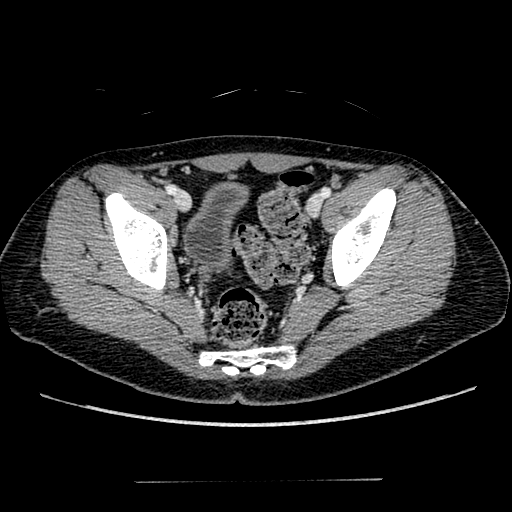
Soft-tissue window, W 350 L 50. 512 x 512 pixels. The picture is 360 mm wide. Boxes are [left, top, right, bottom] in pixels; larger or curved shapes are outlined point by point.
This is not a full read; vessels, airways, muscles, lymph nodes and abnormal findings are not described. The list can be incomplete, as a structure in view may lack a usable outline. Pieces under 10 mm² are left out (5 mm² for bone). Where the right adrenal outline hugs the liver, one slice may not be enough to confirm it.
CT, axial slice, boy aged 15, with intravenous and oral contrast.
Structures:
| Organ or tissue | Where |
|---|---|
| Bladder | outline 224,181 243,184 248,188 249,196 229,226 230,260 228,264 211,266 197,261 184,250 182,236 205,192 212,185 |
| Rectum | outline 232,286 250,288 263,299 267,307 267,320 262,333 254,341 242,347 221,346 214,342 209,334 209,316 212,304 221,292 |
| Large bowel | outline 292,169 312,172 317,180 298,198 308,218 307,240 313,258 301,278 294,283 263,290 236,271 237,259 231,236 240,222 260,226 256,209 258,195 275,184 279,172 |
| Bone | outline 113,193 121,194 136,211 144,213 164,229 167,240 166,277 164,285 159,289 130,275 121,259 106,209 106,199; outline 290,345 292,345 296,351 296,360 287,369 282,369 272,363 256,361 252,365 263,365 265,370 260,374 255,374 250,371 250,365 239,366 225,359 222,360 217,358 210,365 204,366 199,362 200,356 203,352 225,352 231,349 239,352 256,348 278,348; [222, 367, 239, 375]; outline 385,188 393,191 396,202 380,248 375,257 353,281 345,286 338,285 331,261 333,239 339,230 355,218 366,204 |
| Body surface (skin) | outline 230,134 287,136 385,150 408,156 429,168 483,226 510,270 510,296 499,322 468,341 393,377 326,401 270,409 241,405 204,407 153,397 92,373 14,332 1,295 1,247 26,210 52,182 75,163 100,152 |